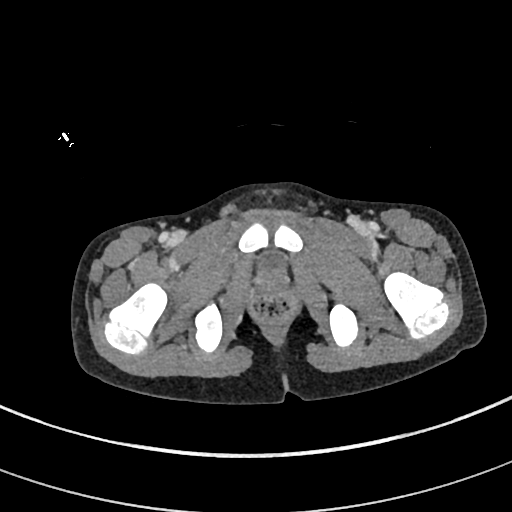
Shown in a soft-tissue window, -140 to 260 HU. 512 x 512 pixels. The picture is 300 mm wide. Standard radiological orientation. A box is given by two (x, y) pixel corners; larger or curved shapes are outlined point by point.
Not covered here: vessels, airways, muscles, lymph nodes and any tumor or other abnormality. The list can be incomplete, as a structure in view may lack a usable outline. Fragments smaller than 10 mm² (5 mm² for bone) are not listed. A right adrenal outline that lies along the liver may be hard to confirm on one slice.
CT, axial slice, male, 7 years old, contrast given.
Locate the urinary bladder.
Outline (270, 249) (281, 252) (286, 259) (286, 270) (283, 274) (277, 277) (266, 277) (262, 275) (258, 270) (258, 256) (263, 251); about 2.5 cm² on this slice.
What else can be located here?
- Rectum: outline (280, 291) (288, 291) (294, 295) (296, 299) (296, 307) (292, 314) (283, 323) (275, 326) (269, 326) (259, 322) (250, 311) (250, 302) (252, 298) (259, 294); about 4.5 cm² on this slice
- Prostate: (263, 278)-(281, 286)
- Right proximal femur: outline (147, 284) (159, 286) (165, 292) (167, 301) (154, 322) (149, 335) (144, 338) (145, 347) (139, 353) (128, 353) (109, 343) (105, 336) (105, 325) (111, 320) (109, 313) (112, 309) (122, 304); about 9.4 cm² on this slice
- Left proximal femur: outline (395, 272) (404, 273) (441, 292) (441, 302) (447, 306) (447, 318) (442, 326) (421, 338) (414, 338) (411, 335) (410, 329) (389, 301) (385, 291) (386, 279); about 9.2 cm² on this slice
- Other bones: outline (212, 304) (216, 306) (220, 314) (222, 333) (217, 346) (212, 351) (207, 352) (198, 345) (196, 339) (197, 328) (195, 325) (195, 318) (202, 310); outline (254, 224) (259, 224) (266, 230) (267, 244) (263, 247) (260, 247) (250, 252) (243, 252) (239, 248) (239, 241) (242, 235); outline (282, 225) (294, 231) (299, 236) (302, 241) (302, 247) (300, 250) (291, 251) (283, 247) (277, 246) (275, 244) (275, 233); outline (338, 304) (342, 304) (353, 313) (357, 324) (356, 336) (351, 343) (346, 346) (340, 346) (336, 343) (330, 328) (330, 312)
- Outer skin contour: outline (263, 182) (293, 182) (352, 200) (418, 204) (443, 214) (459, 232) (475, 271) (486, 318) (480, 340) (451, 360) (404, 381) (364, 393) (313, 401) (295, 397) (258, 405) (172, 401) (119, 389) (89, 375) (76, 358) (70, 321) (74, 277) (87, 246) (110, 228) (153, 216) (183, 212) (232, 188)